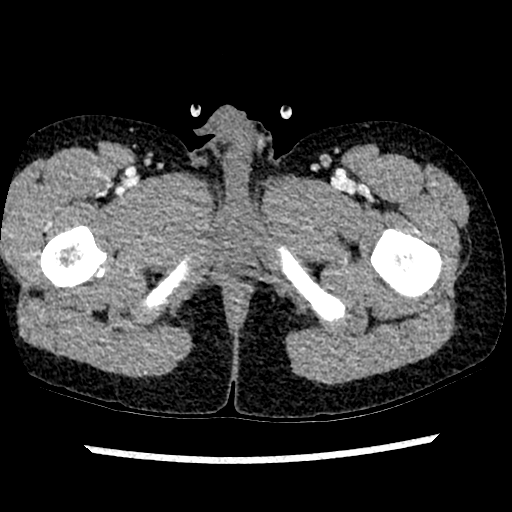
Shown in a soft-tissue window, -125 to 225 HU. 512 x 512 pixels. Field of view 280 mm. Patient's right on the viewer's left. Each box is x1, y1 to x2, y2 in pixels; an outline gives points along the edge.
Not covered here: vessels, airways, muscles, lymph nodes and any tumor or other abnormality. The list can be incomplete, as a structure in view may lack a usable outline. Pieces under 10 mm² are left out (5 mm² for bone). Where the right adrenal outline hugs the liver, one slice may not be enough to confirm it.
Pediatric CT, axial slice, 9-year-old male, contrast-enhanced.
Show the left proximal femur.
Outline [387, 229, 424, 242, 438, 252, 440, 264, 437, 276, 433, 284, 423, 293, 415, 296, 401, 293, 372, 264, 370, 256].
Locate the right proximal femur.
Outline [78, 226, 85, 226, 91, 231, 98, 250, 106, 258, 82, 282, 69, 286, 58, 285, 52, 282, 41, 268, 40, 260, 43, 249, 52, 238].
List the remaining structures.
- Other bones: outline [183, 262, 186, 266, 186, 271, 183, 277, 166, 296, 164, 301, 154, 306, 148, 306, 146, 303, 146, 299, 148, 296]; outline [282, 248, 290, 253, 315, 284, 341, 302, 343, 305, 342, 316, 328, 320, 322, 317, 314, 309, 310, 302, 283, 271, 282, 257, 280, 252]
- Skin surface: outline [223, 107, 236, 108, 258, 122, 281, 149, 289, 148, 307, 135, 325, 128, 356, 122, 392, 121, 419, 128, 453, 150, 474, 174, 485, 194, 497, 225, 505, 263, 507, 303, 497, 338, 486, 357, 453, 377, 397, 401, 353, 413, 304, 419, 254, 417, 233, 409, 192, 416, 139, 411, 78, 395, 35, 377, 16, 344, 1, 298, 0, 272, 1, 210, 28, 141, 37, 131, 59, 120, 81, 115, 108, 115, 146, 122, 186, 142, 193, 142, 206, 118]